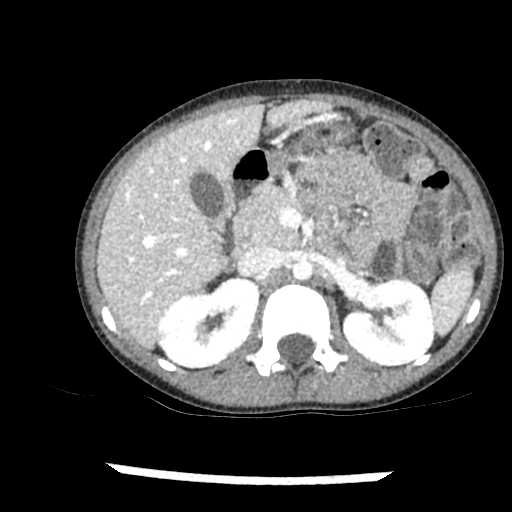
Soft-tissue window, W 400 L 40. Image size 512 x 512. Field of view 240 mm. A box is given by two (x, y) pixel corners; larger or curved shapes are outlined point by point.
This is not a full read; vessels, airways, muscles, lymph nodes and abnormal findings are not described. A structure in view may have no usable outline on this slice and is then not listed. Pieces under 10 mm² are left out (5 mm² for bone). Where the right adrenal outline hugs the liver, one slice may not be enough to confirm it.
Axial CT, 6 y, boy, IV contrast given.
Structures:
Spinal canal: (277, 332)-(315, 365). The liver is at outline (251, 104) (263, 107) (257, 139) (238, 154) (225, 179) (205, 166) (193, 167) (185, 178) (189, 202) (213, 231) (219, 271) (167, 306) (157, 324) (153, 347) (145, 349) (128, 335) (114, 316) (98, 278) (99, 236) (112, 196) (137, 156) (164, 134) (203, 116); (268, 99)-(325, 126). Gallbladder: (187, 168)-(227, 221). Spleen at (431, 263)-(473, 336). Stomach: outline (323, 121) (349, 122) (356, 127) (356, 131) (353, 136) (345, 141) (304, 149) (292, 155) (281, 166) (275, 161) (272, 156) (272, 152) (280, 149) (306, 126). Pancreas at outline (269, 183) (281, 186) (288, 193) (290, 203) (278, 212) (277, 221) (282, 227) (295, 231) (299, 236) (300, 244) (293, 250) (262, 243) (254, 243) (240, 249) (236, 231) (240, 211). Duodenum at outline (254, 147) (265, 150) (280, 171) (270, 178) (239, 210) (235, 223) (236, 260) (234, 268) (228, 272) (221, 267) (214, 225) (224, 216) (229, 206) (226, 183) (233, 165) (246, 150). Small intestine at outline (347, 142) (357, 144) (372, 167) (389, 178) (409, 182) (412, 166) (428, 156) (446, 169) (457, 184) (466, 207) (447, 221) (439, 272) (429, 283) (404, 278) (378, 280) (366, 269) (350, 269) (314, 249) (304, 247) (317, 223) (312, 215) (304, 218) (298, 208) (299, 188) (295, 180) (298, 164) (313, 150). Large intestine: (362, 120)-(426, 179); (442, 210)-(481, 270). Right kidney: outline (236, 278) (251, 280) (258, 289) (255, 315) (244, 342) (227, 357) (211, 365) (192, 368) (171, 361) (157, 341) (158, 328) (170, 306) (184, 296) (211, 293) (226, 281). The left kidney is at outline (388, 280) (404, 280) (417, 285) (427, 297) (433, 320) (433, 339) (427, 350) (418, 358) (398, 365) (379, 365) (370, 361) (351, 346) (343, 331) (345, 316) (355, 310) (366, 312) (379, 326) (385, 326) (393, 319) (390, 308) (368, 308) (362, 298) (368, 284). Bones: (102, 308)-(115, 329); (160, 360)-(173, 369); outline (292, 285) (309, 288) (321, 296) (329, 317) (329, 345) (345, 359) (332, 370) (327, 370) (313, 356) (316, 346) (314, 340) (307, 334) (293, 332) (282, 336) (277, 342) (278, 362) (281, 368) (263, 375) (250, 357) (262, 345) (260, 334) (271, 297) (283, 287); (416, 355)-(427, 364); (466, 301)-(479, 321). Skin surface: outline (282, 78) (345, 82) (378, 92) (415, 110) (439, 127) (464, 152) (482, 178) (495, 206) (503, 242) (503, 271) (489, 322) (456, 366) (425, 389) (396, 403) (354, 411) (270, 413) (246, 417) (201, 409) (158, 391) (123, 366) (101, 342) (84, 311) (75, 272) (76, 236) (88, 195) (108, 162) (142, 129) (193, 98) (239, 82).